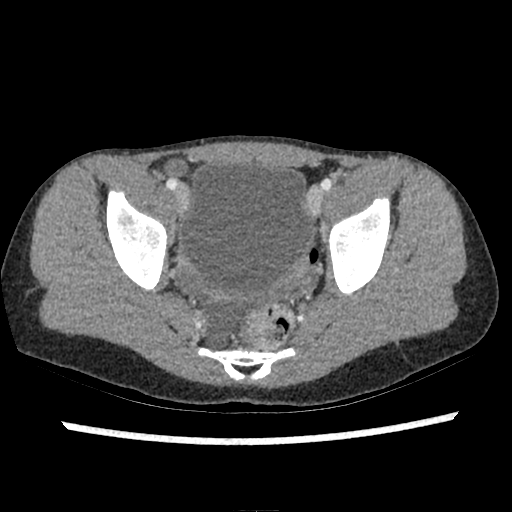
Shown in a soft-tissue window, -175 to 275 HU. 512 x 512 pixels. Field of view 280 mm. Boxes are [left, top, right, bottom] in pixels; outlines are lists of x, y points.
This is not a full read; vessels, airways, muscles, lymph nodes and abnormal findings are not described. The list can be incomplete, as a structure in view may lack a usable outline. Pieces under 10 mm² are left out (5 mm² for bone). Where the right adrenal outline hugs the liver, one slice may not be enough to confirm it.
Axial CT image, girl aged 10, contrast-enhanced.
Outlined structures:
[{"structure": "large intestine", "location": ["outline 171,157 179,157 186,162 189,168 185,175 172,176 165,173 163,169 163,164 167,159", "outline 314,244 317,244 319,250 319,258 315,266 310,271 307,272 290,274"]},
{"structure": "urinary bladder", "location": ["outline 243,161 300,171 305,179 303,202 317,230 308,249 283,279 273,288 257,294 228,293 203,285 177,250 179,225 190,200 194,170 201,164"]},
{"structure": "gonads (ovaries)", "location": ["outline 179,260 185,262 190,267 197,281 203,288 201,294 196,296 191,295 185,293 182,290 177,276 177,263", "outline 296,274 305,274 312,277 314,280 311,288 304,295 299,298 288,299 273,293 272,291 282,282 290,276"]},
{"structure": "rectum", "location": ["outline 270,301 286,303 292,309 295,318 295,326 291,337 282,347 275,350 250,345 239,336 239,325 248,310 257,304"]},
{"structure": "skeleton", "location": ["outline 111,191 123,192 132,207 158,221 165,229 166,247 162,270 157,283 151,289 146,289 132,280 115,257 106,223 108,195", "outline 200,348 205,348 211,352 241,350 249,353 251,351 277,353 279,351 291,348 295,353 293,355 274,361 270,366 269,373 257,379 253,379 251,376 262,366 261,363 255,363 252,365 240,365 232,363 232,367 244,376 241,379 235,379 226,372 223,364 219,360 207,355 200,355 198,353", "outline 377,198 386,198 389,202 388,237 382,258 373,277 347,294 339,289 335,281 329,235 337,223 363,211"]},
{"structure": "outer skin contour", "location": ["outline 233,135 278,136 348,150 396,152 416,158 438,171 457,189 471,209 495,269 497,306 481,339 467,351 384,389 308,407 188,405 162,401 26,354 16,342 1,298 0,267 16,225 40,185 64,164 96,150 149,148"]}]